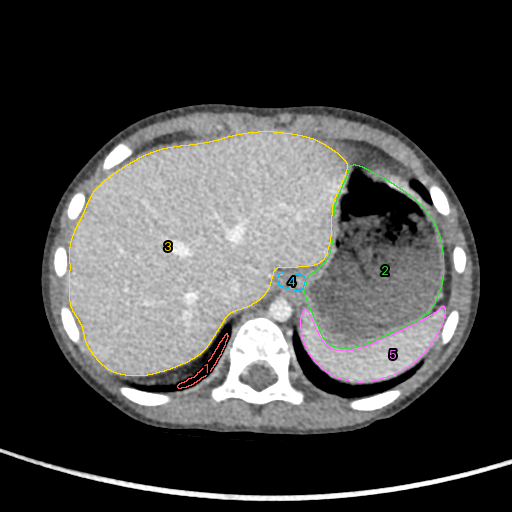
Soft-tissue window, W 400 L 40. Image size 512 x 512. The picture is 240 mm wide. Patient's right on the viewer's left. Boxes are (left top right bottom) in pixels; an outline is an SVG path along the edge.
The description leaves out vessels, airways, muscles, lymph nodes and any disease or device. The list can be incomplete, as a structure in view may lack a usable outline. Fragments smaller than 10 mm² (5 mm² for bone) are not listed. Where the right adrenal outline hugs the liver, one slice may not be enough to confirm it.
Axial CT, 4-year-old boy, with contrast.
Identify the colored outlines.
1: right lung
2: stomach
3: liver
4: esophagus
5: spleen
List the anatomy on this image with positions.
- Spinal canal: (247 364 272 388)
- Right lung: outline M226 333L228 336L225 345L211 370L205 376L193 384L186 387L178 388L177 385L179 383L185 381L188 378L193 377L203 367L211 357L219 342Z; 1.2 cm²
- Left lung: outline M296 337L298 338L303 351L311 363L320 372L339 384H345L348 386H371L374 384H381L383 382H389L391 380L403 377L395 384L386 389L374 391L372 393H366L363 395H341L339 393L327 391L315 384L304 372L298 360L296 349L294 346Z; (412 182 427 199); 3.1 cm²
- Esophagus: (277 272 305 291)
- Liver: outline M258 131L313 138L346 161L347 169L332 205L331 236L324 259L314 265L278 267L265 294L251 305L231 312L207 347L189 361L147 375H125L107 369L88 348L69 301L70 241L91 194L117 170L150 152Z; 102.3 cm²
- Spleen: outline M441 306L445 308L443 322L425 352L405 369L371 381H349L326 372L308 353L300 329V317L306 309L322 340L329 347L351 350L410 326Z; 11.1 cm²
- Stomach: outline M353 164L393 183L429 214L441 240L443 278L435 303L422 317L363 345L338 348L322 337L304 289L308 275L325 261L330 252L334 204Z; 38.3 cm²
- Bones: (54 248 66 275); (61 308 78 341); (67 193 84 219); (104 144 131 168); (121 388 168 405); outline M256 318H266L272 322L280 330L288 345L287 350L290 354L287 365L288 381L289 385L301 394L299 403L283 399L255 403L237 397H227L218 401L213 397V390L222 386L227 379L231 363L230 349L238 331L247 321Z with a hole M258 359H264L278 375L276 383L260 392L240 383L237 379L249 363Z; outline M395 390L399 392L397 397L380 408L372 410H360L354 408L351 405L355 401Z; (430 186 449 214); (442 311 458 342); (453 247 466 272)
- Skin surface: outline M199 104L330 106L368 114L393 126L414 142L450 185L468 220L477 251V310L467 339L453 362L429 388L398 412L359 429L314 435L159 430L140 423L106 400L66 359L48 323L41 285L46 236L62 195L86 162L123 129L159 112Z